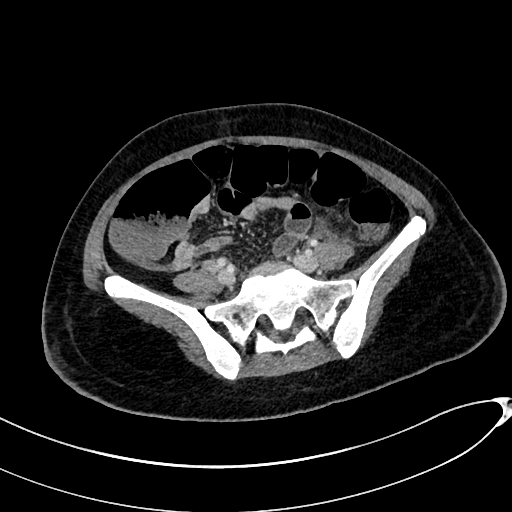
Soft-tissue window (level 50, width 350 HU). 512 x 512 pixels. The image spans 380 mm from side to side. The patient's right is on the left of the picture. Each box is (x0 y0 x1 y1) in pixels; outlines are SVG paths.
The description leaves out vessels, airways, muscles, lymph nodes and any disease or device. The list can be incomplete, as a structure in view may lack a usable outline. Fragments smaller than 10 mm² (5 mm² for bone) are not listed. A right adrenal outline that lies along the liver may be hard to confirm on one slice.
Axial CT image, 15 y, female, with contrast.
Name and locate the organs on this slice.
Small intestine at outline M188 232L189 242L192 245H196L208 238L215 236H232L234 240L231 243L222 247L196 255L189 266L184 269L175 271L171 268V262L175 256V248L181 239Z; (191 144 232 180); outline M208 196V210L205 213H198L193 220L192 214L194 209Z; outline M223 185L252 200L264 196H288L301 200L329 222L332 233L329 237L321 239L307 233L287 255L276 257L271 254L270 246L284 229L283 219L286 210L272 207L248 220L234 219L220 212L215 205L216 191Z. Large intestine at outline M187 156L211 181L212 190L193 208L185 234L173 241L159 260L160 264H168L170 271L145 269L124 259L113 250L108 239V221L118 199L148 170Z; outline M239 142L330 150L352 160L366 172L367 190L380 185L392 198L393 214L385 235L379 241L361 238L356 224L348 216L346 198L331 207H322L311 199L304 186L285 184L270 187L255 198L235 189L228 182L233 160L232 146Z. Bones at outline M115 275L159 296L194 307L209 326L238 354V370L235 377L232 379L225 377L216 370L207 358L205 350L194 331L173 312L148 301L110 295L106 291L104 282L106 278Z; outline M415 216L425 222V229L378 278L369 298L359 345L348 357L338 350L334 332L351 303V295L337 302L333 321L326 329L318 325L308 308L300 305L295 309L289 326L282 329L276 328L266 313H261L242 343L234 339L223 321L210 319L205 313L206 307L236 297L246 279L256 275L274 276L291 268L324 282L352 279L357 287L360 277Z; outline M305 327H307L313 333V339L307 340L299 345L292 347L285 353L279 349L261 352L256 350L258 340L257 335L259 333L274 343L285 344L288 342H292Z. The skin surface is at outline M264 103L308 106L348 120L396 146L432 172L447 188L499 264L507 288V302L499 322L479 345L461 357L358 397L275 419L178 421L147 417L113 409L77 392L56 374L46 358L42 339V307L58 244L83 195L110 159L147 128L187 112Z.